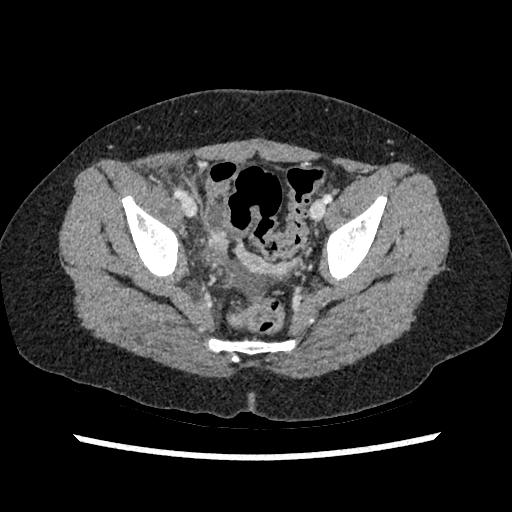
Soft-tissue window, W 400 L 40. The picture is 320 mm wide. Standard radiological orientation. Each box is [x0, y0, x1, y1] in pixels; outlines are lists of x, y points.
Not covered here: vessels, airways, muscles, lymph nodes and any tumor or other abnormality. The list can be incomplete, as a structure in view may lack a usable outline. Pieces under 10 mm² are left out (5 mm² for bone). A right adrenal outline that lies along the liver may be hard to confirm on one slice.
Axial CT image, girl, 10 years old, IV contrast given.
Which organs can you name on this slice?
Gonad (ovary), small intestine, large intestine, rectum and uterus and cervix.
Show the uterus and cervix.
Outline 239,241 241,241 245,248 252,254 261,257 270,264 280,264 283,267 283,273 281,275 267,275 255,273 248,269 239,261 233,252 233,247.
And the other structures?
Gonad (ovary): [201, 247, 224, 262]
Small intestine: [204, 160, 238, 233]
Large intestine: outline 249,164 260,165 280,178 283,184 278,215 281,224 288,207 286,170 291,166 306,166 325,175 321,188 308,207 307,242 289,258 268,260 251,251 241,239 225,248 208,243 210,237 226,229 227,201 234,178 242,167
Rectum: [226, 297, 286, 337]
Bones: outline 126,196 131,196 141,209 174,233 178,249 176,265 170,274 166,276 156,275 149,270 139,256 122,204 122,199; [209, 339, 294, 353]; [232, 357, 237, 360]; outline 379,196 384,196 386,203 367,253 351,273 343,278 335,278 330,273 327,261 327,241 329,237 338,228 363,213
Skin surface: outline 221,88 293,89 331,96 389,120 433,150 478,194 510,240 510,297 497,331 477,347 438,365 404,397 352,415 318,421 277,422 249,413 216,417 155,409 49,373 28,361 16,343 1,297 1,232 40,182 76,147 104,126 170,98